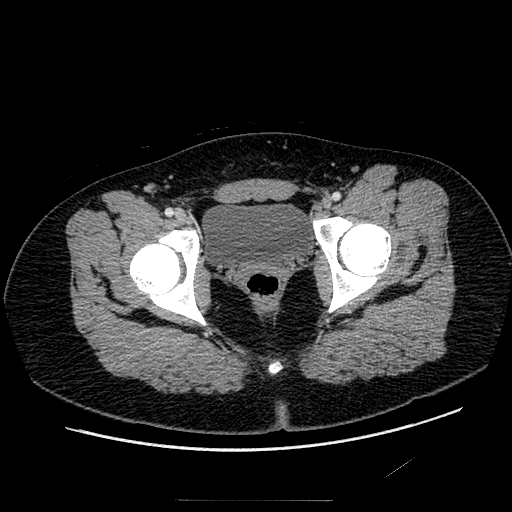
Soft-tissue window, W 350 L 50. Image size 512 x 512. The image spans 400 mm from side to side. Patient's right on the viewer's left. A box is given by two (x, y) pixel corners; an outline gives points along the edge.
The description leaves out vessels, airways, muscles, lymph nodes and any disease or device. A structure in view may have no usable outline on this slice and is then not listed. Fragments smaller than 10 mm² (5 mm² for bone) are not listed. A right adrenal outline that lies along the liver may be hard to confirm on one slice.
Axial CT, 16-year-old girl, IV and oral contrast given.
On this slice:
The urinary bladder is at outline (221, 204) (295, 206) (310, 223) (313, 247) (306, 253) (271, 262) (210, 263) (204, 257) (202, 218) (209, 208). Rectum at outline (257, 272) (271, 273) (275, 275) (280, 281) (279, 291) (269, 304) (262, 304) (255, 300) (248, 292) (245, 286) (246, 278) (250, 274). Right femoral head: outline (151, 244) (159, 244) (168, 247) (175, 254) (178, 261) (179, 275) (176, 282) (169, 289) (161, 293) (149, 293) (141, 290) (131, 275) (131, 263) (134, 256) (142, 248). Left femoral head: outline (367, 223) (379, 226) (388, 233) (390, 237) (390, 254) (382, 272) (372, 275) (360, 275) (354, 273) (345, 265) (342, 260) (340, 247) (344, 236) (349, 230). Other bones at outline (173, 230) (194, 230) (198, 237) (199, 249) (194, 272) (193, 290) (196, 306) (203, 318) (204, 324) (156, 305) (149, 296) (151, 294) (167, 294) (182, 284) (186, 278) (187, 268) (182, 252) (177, 251) (170, 245) (164, 245) (159, 242) (161, 237); (270, 362)-(281, 372); outline (337, 216) (352, 223) (351, 227) (337, 241) (336, 258) (339, 265) (343, 270) (348, 269) (360, 276) (374, 275) (377, 279) (371, 287) (342, 306) (329, 311) (333, 296) (331, 270) (324, 251) (316, 238) (313, 222) (315, 220). The skin surface is at outline (246, 132) (292, 132) (352, 146) (418, 154) (453, 168) (478, 190) (511, 247) (509, 296) (491, 354) (478, 373) (444, 391) (367, 421) (323, 431) (276, 431) (255, 437) (191, 435) (125, 423) (67, 403) (35, 383) (18, 349) (4, 302) (4, 288) (14, 260) (35, 226) (59, 203) (102, 178) (159, 160) (206, 140).